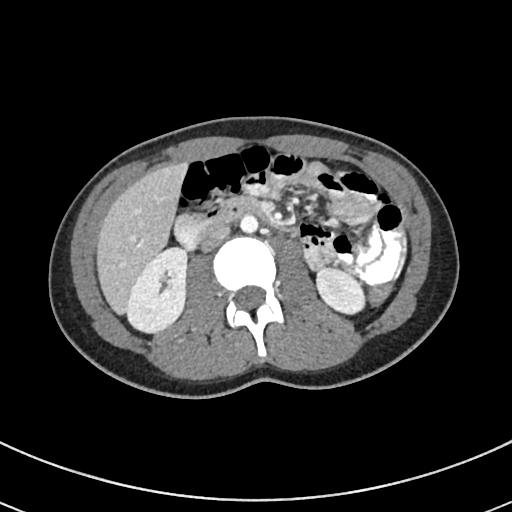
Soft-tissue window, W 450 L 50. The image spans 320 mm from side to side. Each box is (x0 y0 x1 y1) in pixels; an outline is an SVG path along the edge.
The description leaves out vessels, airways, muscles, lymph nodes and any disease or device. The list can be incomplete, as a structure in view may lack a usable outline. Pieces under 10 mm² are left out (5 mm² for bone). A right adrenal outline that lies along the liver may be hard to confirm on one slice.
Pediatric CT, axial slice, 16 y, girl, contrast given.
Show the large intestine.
Outline M253 145H262L269 150V165L256 173L247 174L241 181L239 193L230 197L216 196L205 211L192 210L176 214L189 162L229 154Z; (366 282 393 308); 16.0 cm².
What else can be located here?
Liver: outline M183 162H187V167L167 243L144 265L129 289L125 311L118 314L106 299L98 276L97 250L104 220L115 201L140 179Z; 28.4 cm²
Right kidney: outline M171 247L181 248L186 253L183 309L177 319L161 331L155 333L141 331L128 320L131 290L146 265L159 253Z; 15.0 cm²
Duodenum: outline M235 203L249 204L258 209L277 225L282 227L295 226L297 230L293 233L281 231L256 212L245 210L233 221H217L207 227L201 235L198 246L191 251L186 250L176 238L174 234V223L181 214L188 212L204 213L214 206L222 207Z; 7.4 cm²
Pancreas: (221 196 260 207)
Spinal canal: (235 286 265 309)
Small intestine: outline M279 152L318 161L330 168L357 170L390 196L402 212L407 233L405 262L396 279L364 285L341 268L336 258L315 272L310 269L298 237L300 221L307 220L364 242L371 223L352 226L328 215L326 199L315 189L301 184L284 186L278 200L244 194L242 183L246 176L267 169L271 156Z; 42.2 cm²
Left kidney: (316 267 365 314); 6.8 cm²
Bones: outline M239 237L254 238L266 245L275 265L272 287L283 321H270L264 326L262 332L266 351L264 356L258 354L255 338L245 325L232 326L229 323L226 310L231 301L237 311L246 312L256 324L257 311L265 303L266 291L258 285H245L234 291L229 290L218 281L214 272L213 261L220 248L226 242Z
Skin surface: outline M235 116L299 118L368 136L404 156L437 192L451 220L457 243L459 272L455 292L444 315L430 333L389 367L338 387L304 389L277 383H257L218 397L184 399L144 391L115 379L91 363L62 332L50 303L48 269L56 232L79 192L107 163L141 142L185 126Z